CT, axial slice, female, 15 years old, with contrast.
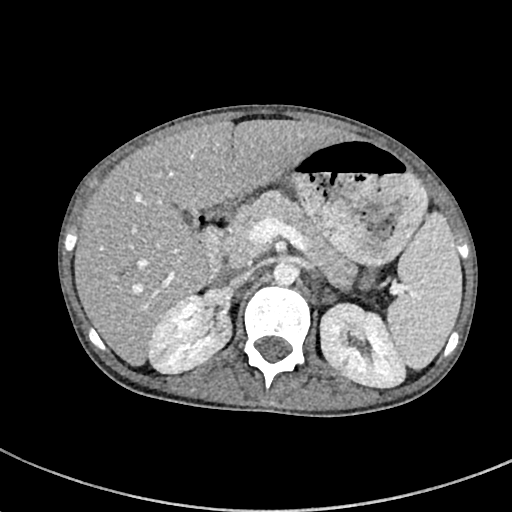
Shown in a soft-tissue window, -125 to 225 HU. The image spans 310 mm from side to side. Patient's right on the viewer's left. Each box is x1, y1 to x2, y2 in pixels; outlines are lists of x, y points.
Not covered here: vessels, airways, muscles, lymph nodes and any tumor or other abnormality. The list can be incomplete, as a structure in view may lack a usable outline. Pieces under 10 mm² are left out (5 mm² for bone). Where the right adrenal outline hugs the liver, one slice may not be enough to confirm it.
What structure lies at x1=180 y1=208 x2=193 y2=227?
Gallbladder.
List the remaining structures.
Spinal canal: outline [272, 341, 277, 341, 283, 349, 282, 357, 273, 361, 268, 360, 262, 352, 263, 347, 267, 343]
Liver: outline [247, 120, 308, 122, 362, 137, 344, 137, 317, 145, 259, 186, 233, 199, 200, 210, 182, 206, 178, 211, 179, 220, 196, 237, 205, 254, 205, 278, 198, 291, 179, 297, 159, 315, 149, 333, 144, 361, 138, 365, 130, 363, 100, 334, 80, 298, 75, 258, 86, 203, 106, 174, 139, 147, 196, 126, 230, 121, 235, 127]
Spleen: outline [436, 211, 444, 216, 457, 250, 461, 274, 460, 303, 455, 322, 443, 344, 426, 364, 412, 368, 404, 360, 388, 327, 386, 310, 409, 289, 397, 273, 400, 257, 427, 215]
Stomach: outline [351, 139, 371, 140, 395, 153, 415, 173, 427, 193, 427, 209, 417, 229, 399, 253, 383, 265, 361, 264, 341, 254, 319, 232, 286, 180, 288, 169, 302, 155, 323, 144]
Pancreas: outline [269, 191, 278, 191, 286, 195, 322, 238, 357, 267, 351, 292, 345, 293, 334, 286, 325, 272, 308, 257, 311, 241, 303, 232, 271, 216, 260, 219, 247, 234, 247, 240, 251, 244, 268, 244, 270, 249, 244, 267, 233, 268, 224, 261, 221, 239, 234, 227, 238, 208, 241, 204, 254, 205]
Duodenum: outline [206, 210, 222, 210, 227, 212, 231, 216, 233, 222, 231, 228, 219, 237, 221, 262, 217, 275, 211, 283, 208, 283, 207, 281, 208, 257, 206, 250, 196, 235, 193, 226, 196, 215]
Small intestine: outline [368, 267, 381, 268, 381, 270, 371, 289, 369, 291, 364, 291, 358, 287, 357, 281, 361, 272]
Right kidney: outline [190, 295, 201, 297, 206, 312, 212, 316, 225, 312, 231, 321, 231, 333, 226, 343, 204, 361, 179, 373, 164, 373, 152, 366, 148, 359, 150, 336, 162, 314, 177, 301]
Left kidney: outline [343, 302, 375, 312, 382, 319, 404, 367, 405, 378, 401, 383, 389, 388, 361, 385, 346, 378, 326, 360, 321, 348, 320, 320, 329, 308]
Bones: x1=66 y1=234 x2=75 y2=249; x1=90 y1=329 x2=104 y2=348; outline [273, 286, 291, 290, 303, 298, 309, 312, 309, 326, 301, 345, 303, 361, 296, 363, 290, 371, 278, 372, 267, 387, 263, 372, 249, 363, 245, 351, 248, 340, 245, 312, 248, 303, 258, 291] with a hole [272, 334, 286, 339, 293, 350, 282, 360, 271, 364, 254, 348, 253, 342, 259, 337]; x1=445 y1=333 x2=457 y2=354; x1=458 y1=245 x2=467 y2=256
Skin surface: outline [242, 104, 303, 106, 361, 122, 411, 151, 437, 175, 454, 197, 475, 247, 475, 306, 459, 356, 445, 375, 422, 395, 395, 407, 338, 417, 197, 407, 148, 397, 120, 385, 104, 373, 84, 349, 72, 325, 58, 273, 60, 229, 76, 188, 95, 165, 136, 136, 181, 116]